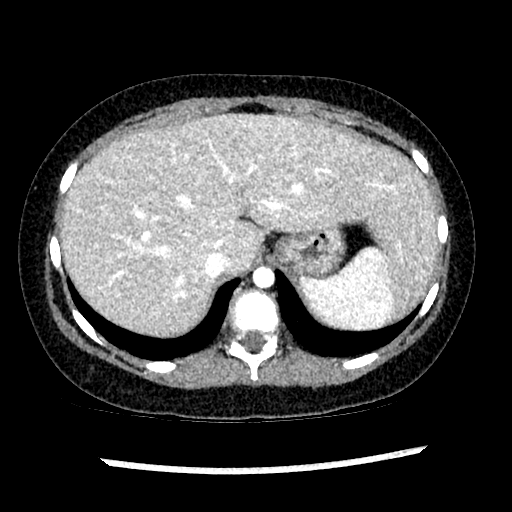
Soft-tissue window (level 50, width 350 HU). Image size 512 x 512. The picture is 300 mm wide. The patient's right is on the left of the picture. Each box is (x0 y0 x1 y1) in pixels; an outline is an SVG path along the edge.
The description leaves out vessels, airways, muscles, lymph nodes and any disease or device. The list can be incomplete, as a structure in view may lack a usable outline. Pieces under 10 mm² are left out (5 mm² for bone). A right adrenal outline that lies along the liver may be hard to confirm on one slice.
Transverse CT slice, female aged 9, IV contrast given.
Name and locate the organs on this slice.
The liver is at outline M234 113L266 114L322 124L392 150L418 169L431 193L436 252L427 283L404 316L394 322L391 320L393 282L389 257L361 223L300 232L269 231L246 268L234 273L223 271L215 276L203 315L191 329L179 335L151 336L126 329L102 316L82 297L64 267L61 222L66 196L83 167L104 148L122 138L199 118Z. Right lung: outline M232 281H236L237 284L231 291L221 324L211 340L202 347L192 349L184 355L176 349L175 354L168 359L141 357L131 353L125 347L116 345L84 316L73 297L75 291L98 316L122 330L156 340H177L195 330L206 319L218 291Z. Spinal canal at outline M250 331H257L262 335L263 341L261 346L258 348L251 349L247 347L243 341L244 334Z. Stomach at outline M334 228L338 229L343 236L344 254L340 265L332 273L322 277L307 275L293 270L276 257V245L282 236Z. Left lung at outline M278 272L291 285L309 317L326 330L332 332H375L393 326L408 317L409 321L392 339L378 347L348 355L317 353L294 336L282 316L276 278Z. The spleen is at outline M368 246L382 251L388 261L391 281L389 320L372 329H346L323 321L306 300L301 278L329 277Z. The skeleton is at (49 237 60 266); (60 164 76 192); outline M74 310L78 312L92 327L95 335L101 343L90 337L80 327L74 318Z; (146 361 175 372); outline M266 335L270 337L275 336V351L272 355L261 361L257 366V379L254 380L251 378L249 365L241 358L232 355L229 352V350L232 342H236L249 354H259L263 350V346L268 341L265 337Z; outline M256 291L267 296L274 304L277 323L272 331H262L258 329H247L243 331L235 324L236 318L234 309L237 301L244 294Z; outline M371 353H375L377 357L368 364L358 368L351 369L346 368L343 365L346 361Z; (412 150 428 172); (420 284 438 314); (437 216 447 242). The outer skin contour is at outline M201 73L295 74L355 82L389 96L408 109L448 154L465 188L473 218L475 259L471 285L463 311L444 348L427 370L400 392L380 401L306 419H246L218 423L166 415L148 416L113 407L87 394L72 383L46 353L26 309L18 268L22 211L36 172L65 131L102 100L143 82Z.